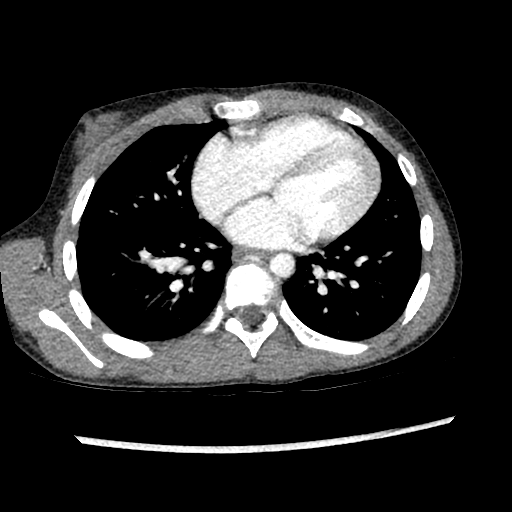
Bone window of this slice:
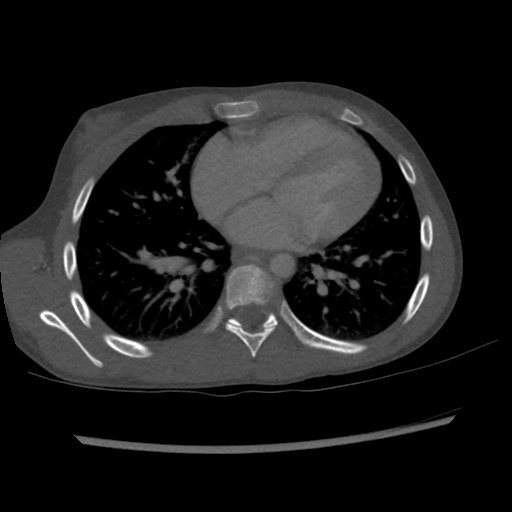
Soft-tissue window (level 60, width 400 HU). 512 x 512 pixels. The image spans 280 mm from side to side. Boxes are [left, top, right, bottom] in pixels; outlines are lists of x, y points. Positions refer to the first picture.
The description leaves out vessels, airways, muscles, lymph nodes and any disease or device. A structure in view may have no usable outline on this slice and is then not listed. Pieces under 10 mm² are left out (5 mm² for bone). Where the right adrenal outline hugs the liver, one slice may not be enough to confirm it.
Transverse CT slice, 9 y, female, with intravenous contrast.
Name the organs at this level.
Right breast, right lung, heart, esophagus, vertebral canal and left lung.
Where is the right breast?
Outline 154,93 165,94 168,97 167,102 121,127 84,156 75,166 72,166 66,145 78,120 85,112 106,104.
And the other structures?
- Right lung: outline 215,120 225,125 196,153 189,170 189,195 197,218 214,228 229,246 230,263 223,273 219,296 211,310 182,333 163,338 123,335 88,304 82,291 76,247 90,195 120,155 151,130 162,126 209,124 with a hole 186,152 188,160 176,174 183,192 180,197 165,180 165,171 180,161 with a hole 154,190 172,197 156,202 151,196 with a hole 204,240 224,247 210,250 202,243 with a hole 143,245 155,255 161,255 164,249 169,255 189,257 196,264 211,257 217,267 212,272 198,273 194,280 196,293 187,301 187,293 182,291 170,311 168,303 161,309 163,301 172,296 167,291 144,311 150,299 170,279 146,266 130,262 120,253 123,251 134,257
- Heart: outline 302,112 322,115 343,124 371,149 380,167 380,186 375,198 346,230 305,253 228,241 197,210 192,199 192,173 200,152 215,134 232,125 266,123 279,116
- Esophagus: [232, 246, 258, 259]
- Vertebral canal: outline 248,305 260,306 266,313 265,319 257,327 248,327 244,325 237,316 238,310 241,307
- Left lung: outline 365,134 388,152 411,191 419,218 419,272 405,306 384,329 367,337 343,337 339,335 339,329 334,333 330,331 327,323 319,330 307,325 292,310 283,288 299,270 302,258 318,254 322,261 327,260 327,248 355,226 378,199 382,191 382,166 with a hole 344,243 352,247 349,253 340,253 335,248 with a hole 387,249 394,253 380,265 375,262 with a hole 363,253 370,256 370,261 356,268 351,262 with a hole 312,261 356,278 360,288 351,294 331,281 328,294 319,296 314,285 303,286 303,279 310,272 301,269
- Bone: outline 43,309 48,309 54,312 74,333 84,347 94,357 100,360 103,365 101,367 94,365 78,345 66,333 57,328 46,325 39,318 38,315 39,312; outline 68,241 72,242 74,245 76,260 75,272 70,280 67,278 65,274 62,259 64,244; outline 74,289 83,298 90,311 90,328 86,327 81,322 70,303 69,293 71,290; outline 90,178 93,178 94,180 91,191 81,215 74,224 71,220 71,214 75,199 83,185; outline 105,333 112,333 123,338 142,343 150,350 152,354 149,357 145,358 132,358 121,354 105,343 102,338 102,335; [204, 305, 223, 331]; outline 221,100 225,100 228,102 255,100 258,103 259,110 248,118 221,117 218,116 215,109 216,104; outline 250,263 255,264 264,270 269,276 274,284 271,290 272,293 270,294 268,300 262,305 252,302 246,305 237,305 229,309 225,303 228,276 234,268; outline 270,312 273,313 275,316 277,320 277,325 274,330 262,342 255,356 253,357 250,353 249,348 235,334 227,330 225,328 225,324 230,318 235,318 242,325 244,330 250,333 261,331 263,328 262,324 267,319 267,315; outline 283,300 285,301 291,312 311,330 337,340 363,344 367,346 366,349 356,354 341,354 324,349 310,347 302,343 291,327 280,315 280,306; [339, 108, 363, 125]; [398, 155, 416, 184]; outline 425,273 429,274 430,282 424,300 414,315 407,322 403,323 408,302 420,278; outline 425,215 428,215 431,218 433,225 433,241 431,247 428,250 423,247 420,238 420,225 422,218
- Body surface (skin): outline 283,82 328,84 361,94 391,113 422,150 451,207 461,248 459,290 441,326 421,345 392,361 352,373 282,385 104,389 64,381 29,357 14,337 1,300 1,234 40,205 52,181 60,153 79,117 88,109 163,90